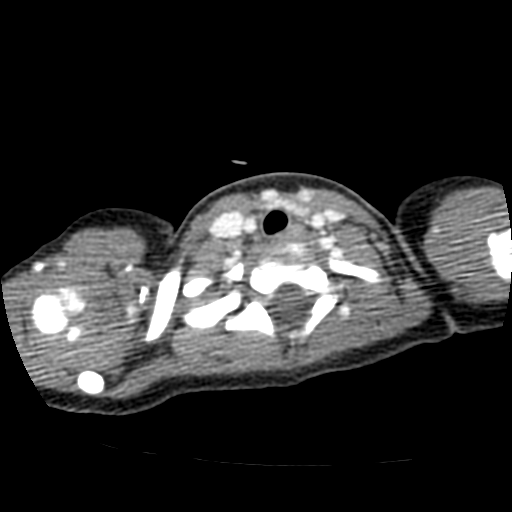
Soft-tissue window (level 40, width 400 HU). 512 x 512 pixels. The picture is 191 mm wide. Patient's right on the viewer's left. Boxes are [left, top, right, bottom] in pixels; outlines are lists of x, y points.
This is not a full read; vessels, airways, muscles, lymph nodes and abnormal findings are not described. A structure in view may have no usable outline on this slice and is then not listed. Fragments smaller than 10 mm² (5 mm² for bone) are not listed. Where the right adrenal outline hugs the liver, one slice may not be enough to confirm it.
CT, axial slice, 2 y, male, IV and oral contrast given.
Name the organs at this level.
Spinal canal and esophagus.
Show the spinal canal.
Outline 289,282 299,284 303,287 307,292 310,301 309,309 305,319 298,327 292,329 279,325 273,318 269,309 269,299 272,291 276,287.
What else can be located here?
Esophagus: [280, 224, 303, 240]
Skeleton: outline 66,288 75,293 76,297 83,303 83,307 75,312 61,330 55,333 42,332 36,326 33,318 32,310 34,308 35,301 42,295 52,296 57,294 58,290; [66, 329, 79, 341]; [78, 371, 103, 393]; outline 174,270 179,273 179,284 170,317 159,335 153,339 147,340 146,337 154,312 159,284 167,274; [183, 277, 211, 297]; outline 234,291 236,291 240,295 238,305 234,309 227,312 212,326 204,328 193,327 185,320 185,315 192,309 223,298; [225, 263, 243, 280]; outline 253,301 259,302 266,311 273,327 273,332 271,335 258,330 238,330 226,328 226,322 230,318 233,318 241,313 246,308 247,305; outline 264,261 276,262 285,266 300,265 302,266 302,270 315,265 325,273 328,287 331,288 327,293 336,296 336,301 333,307 308,333 303,332 312,316 311,311 314,304 322,294 292,281 280,283 270,294 258,291 250,283 251,273; [329, 258, 378, 282]; [338, 304, 350, 319]; outline 508,230 511,246 511,265 508,278 504,278 498,274 497,270 492,263 492,256 488,245 488,238 491,234 499,235
Outer skin contour: outline 271,172 300,172 325,177 381,207 393,206 420,186 439,178 470,175 488,180 510,202 510,208 507,207 511,229 511,281 507,300 510,307 494,325 482,331 426,345 374,365 296,385 191,394 146,411 125,415 73,412 48,401 34,383 1,309 1,304 5,305 1,274 75,220 95,210 126,207 175,217 230,182